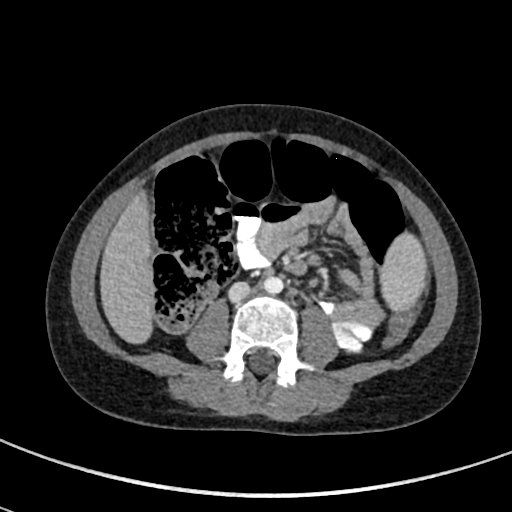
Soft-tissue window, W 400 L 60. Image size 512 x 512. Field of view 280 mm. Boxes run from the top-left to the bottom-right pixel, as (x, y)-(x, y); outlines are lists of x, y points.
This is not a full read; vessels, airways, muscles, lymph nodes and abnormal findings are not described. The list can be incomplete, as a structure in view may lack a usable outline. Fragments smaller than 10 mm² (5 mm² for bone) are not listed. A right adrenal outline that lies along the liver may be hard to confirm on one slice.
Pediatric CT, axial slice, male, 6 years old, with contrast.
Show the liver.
Outline (141, 190) (147, 197) (150, 218) (152, 326) (145, 341) (131, 343) (116, 332) (104, 313) (100, 278) (105, 244) (126, 207); area 18.2 cm².
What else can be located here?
Spleen: outline (403, 231) (411, 232) (418, 239) (425, 256) (427, 272) (423, 290) (415, 305) (408, 310) (397, 311) (390, 309) (384, 301) (379, 284) (379, 273) (390, 245); area 8.8 cm²
Small bowel: outline (332, 152) (352, 156) (373, 172) (373, 177) (347, 201) (346, 206) (349, 223) (373, 261) (374, 296) (386, 313) (359, 354) (339, 348) (326, 313) (310, 295) (313, 293) (327, 301) (354, 297) (354, 292) (338, 277) (338, 270) (348, 268) (361, 278) (360, 257) (343, 238) (328, 235) (325, 223) (310, 224) (305, 245) (288, 248) (272, 264) (254, 269) (242, 266) (236, 245) (238, 223) (233, 208) (237, 202) (260, 206) (266, 201) (298, 205) (326, 201) (333, 192); area 32.2 cm²
Large bowel: outline (275, 138) (303, 140) (327, 153) (329, 195) (317, 202) (292, 201) (279, 191) (274, 176) (271, 191) (260, 201) (249, 202) (231, 193) (231, 238) (240, 270) (189, 329) (177, 334) (164, 332) (155, 320) (151, 283) (150, 200) (156, 172) (180, 158) (199, 152) (213, 155) (217, 171) (222, 150) (230, 142) (258, 139) (269, 147); outline (378, 179) (387, 182) (396, 191) (404, 216) (403, 229) (391, 240) (379, 264) (370, 253) (366, 242) (353, 226) (349, 217) (350, 201) (371, 182); outline (421, 299) (424, 300) (423, 306) (415, 323) (407, 332) (407, 335) (400, 344) (395, 345) (390, 350) (385, 350) (381, 344) (386, 333) (388, 319) (391, 312) (407, 312) (413, 309); area 67.6 cm²
Bone: outline (262, 297) (284, 303) (295, 315) (296, 357) (312, 369) (297, 368) (294, 372) (293, 384) (288, 383) (284, 386) (278, 383) (277, 371) (281, 357) (266, 345) (253, 345) (242, 354) (244, 364) (240, 379) (232, 381) (231, 377) (224, 376) (228, 365) (223, 358) (231, 347) (232, 329) (238, 309) (251, 300)
Body surface (skin): outline (239, 103) (314, 108) (365, 126) (399, 150) (449, 209) (475, 266) (481, 302) (481, 329) (477, 354) (465, 383) (456, 396) (431, 417) (395, 431) (335, 436) (227, 430) (174, 431) (110, 417) (84, 401) (63, 378) (48, 340) (46, 285) (54, 251) (72, 215) (91, 190) (149, 136) (190, 114)